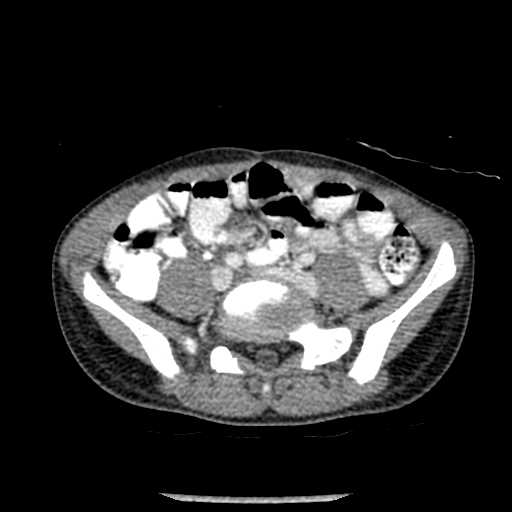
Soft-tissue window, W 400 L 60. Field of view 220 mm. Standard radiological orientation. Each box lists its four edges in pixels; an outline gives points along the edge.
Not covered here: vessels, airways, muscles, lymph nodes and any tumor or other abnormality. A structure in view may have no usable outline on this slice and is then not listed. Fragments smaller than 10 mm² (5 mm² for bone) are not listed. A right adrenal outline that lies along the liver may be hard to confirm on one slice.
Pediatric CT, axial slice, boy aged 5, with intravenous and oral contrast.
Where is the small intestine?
Outline (260, 159) (295, 176) (329, 177) (353, 182) (373, 190) (386, 200) (395, 218) (376, 254) (377, 268) (389, 286) (385, 296) (370, 295) (357, 261) (348, 255) (306, 250) (272, 265) (253, 267) (237, 249) (229, 246) (216, 253) (209, 262) (173, 259) (162, 251) (158, 226) (133, 226) (128, 221) (129, 212) (139, 201) (167, 184) (220, 176).
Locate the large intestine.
Outline (124, 220) (133, 228) (147, 227) (159, 230) (158, 287) (155, 299) (150, 301) (137, 302) (120, 292) (110, 283) (103, 266) (103, 251) (108, 237) (114, 227); left=378, top=220, right=420, bottom=287.
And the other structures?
Bones: outline (87, 273) (100, 289) (118, 306) (158, 331) (167, 340) (171, 354) (179, 370) (172, 377) (166, 376) (155, 367) (141, 342) (127, 325) (111, 312) (91, 302) (84, 296) (84, 278); left=210, top=346, right=240, bottom=373; outline (257, 283) (275, 284) (281, 288) (281, 292) (276, 297) (266, 296) (264, 294) (261, 295) (261, 298) (268, 301) (261, 301) (255, 306) (255, 309) (253, 309) (250, 313) (245, 311) (244, 313) (247, 316) (246, 317) (243, 315) (235, 315) (232, 313) (228, 313) (224, 308) (224, 304) (234, 290) (241, 285); left=290, top=323, right=351, bottom=369; outline (444, 242) (452, 250) (455, 266) (454, 275) (432, 290) (407, 313) (392, 334) (373, 378) (361, 384) (358, 383) (354, 377) (349, 375) (349, 372) (361, 351) (368, 328) (398, 309) (421, 286) (433, 267)
Skin surface: outline (220, 146) (258, 152) (306, 150) (346, 160) (373, 170) (447, 209) (464, 224) (474, 251) (473, 291) (467, 326) (453, 361) (426, 393) (403, 407) (387, 412) (304, 426) (251, 428) (140, 407) (111, 395) (85, 373) (64, 339) (53, 298) (52, 259) (62, 231) (89, 202) (130, 176) (176, 156)